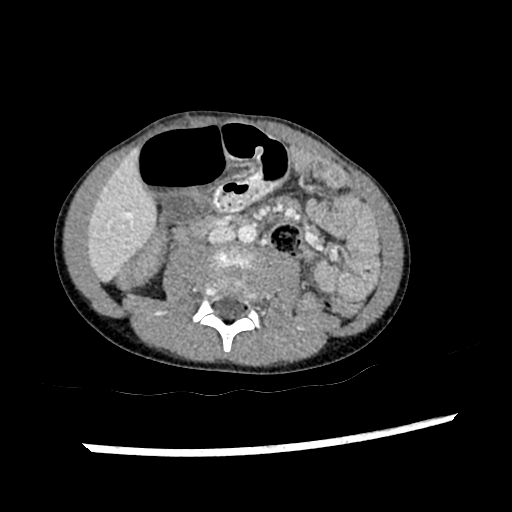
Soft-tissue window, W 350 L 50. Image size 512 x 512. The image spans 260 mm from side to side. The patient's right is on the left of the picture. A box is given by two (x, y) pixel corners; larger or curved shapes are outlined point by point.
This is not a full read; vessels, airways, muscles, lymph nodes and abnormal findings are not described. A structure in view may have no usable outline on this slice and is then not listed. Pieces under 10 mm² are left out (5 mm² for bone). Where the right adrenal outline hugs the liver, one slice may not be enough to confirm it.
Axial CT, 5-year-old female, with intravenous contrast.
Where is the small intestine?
Outline (231, 120) (253, 122) (284, 142) (333, 160) (351, 175) (370, 202) (376, 217) (381, 267) (377, 286) (364, 298) (355, 316) (334, 313) (334, 306) (307, 279) (304, 264) (299, 259) (279, 255) (270, 248) (267, 239) (269, 228) (292, 222) (301, 229) (304, 243) (331, 264) (336, 265) (345, 251) (338, 238) (317, 225) (306, 213) (306, 203) (310, 198) (321, 202) (331, 193) (330, 190) (318, 182) (306, 182) (302, 175) (291, 169) (278, 189) (243, 211) (222, 217) (201, 241) (191, 244) (173, 242) (169, 221) (157, 216) (156, 203) (140, 178) (137, 166) (140, 145) (149, 135) (165, 128); 58.9 cm².
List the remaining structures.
- Liver: outline (136, 147) (136, 170) (143, 187) (153, 200) (155, 224) (146, 241) (103, 282) (94, 273) (88, 258) (90, 216) (110, 176) (124, 156); 14.3 cm²
- Large intestine: outline (159, 219) (164, 219) (167, 222) (171, 236) (169, 251) (159, 271) (149, 282) (142, 286) (125, 290) (116, 287) (112, 284) (111, 280) (123, 264) (148, 241); (295, 291)-(334, 313); 6.8 cm²
- Duodenum: (237, 218)-(250, 225)
- Bones: outline (205, 301) (208, 303) (212, 310) (211, 312) (226, 326) (230, 326) (239, 319) (247, 318) (252, 311) (255, 312) (257, 315) (258, 326) (255, 325) (250, 330) (243, 330) (238, 332) (232, 338) (229, 351) (225, 351) (222, 336) (214, 327) (203, 324) (198, 320) (194, 321) (194, 316)
- Skin surface: outline (188, 112) (214, 112) (237, 118) (271, 117) (293, 122) (322, 137) (369, 173) (386, 191) (407, 233) (409, 275) (397, 310) (368, 344) (333, 363) (291, 373) (259, 375) (191, 369) (154, 361) (119, 347) (95, 330) (77, 311) (60, 280) (54, 253) (56, 222) (66, 197) (85, 171) (105, 152) (166, 118)